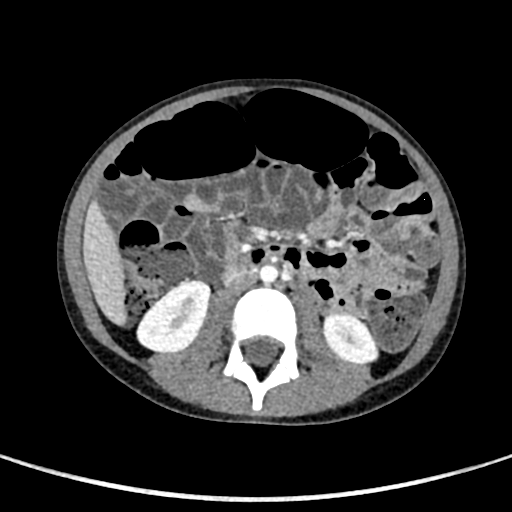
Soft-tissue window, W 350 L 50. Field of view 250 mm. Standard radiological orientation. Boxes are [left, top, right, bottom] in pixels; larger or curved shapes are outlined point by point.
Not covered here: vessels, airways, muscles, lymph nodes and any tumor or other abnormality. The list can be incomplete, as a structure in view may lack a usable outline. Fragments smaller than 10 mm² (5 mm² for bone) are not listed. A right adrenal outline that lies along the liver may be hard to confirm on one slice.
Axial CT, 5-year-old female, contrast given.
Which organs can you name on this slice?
Liver, duodenum, small intestine, large intestine, right kidney and left kidney.
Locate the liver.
Outline 93,199 97,201 113,236 123,275 125,321 121,325 113,321 99,305 85,269 83,258 84,225.
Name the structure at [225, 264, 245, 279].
Duodenum.
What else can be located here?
Small intestine: outline 379,131 395,137 431,194 434,215 430,227 439,238 440,254 437,263 428,270 426,288 395,292 384,285 377,285 364,297 359,315 347,312 323,315 308,292 289,286 289,271 276,254 259,266 236,262 226,269 218,282 205,281 195,274 195,259 189,245 180,238 163,240 159,225 147,217 126,219 116,238 94,195 102,170 129,140 137,162 148,176 169,182 198,182 239,172 260,157 312,173 333,172 362,155 371,136
Large intestine: outline 132,218 144,218 154,223 159,228 163,242 184,242 193,260 193,268 186,278 164,292 134,318 130,318 126,311 125,278 118,248 119,233 124,224; outline 268,87 302,90 357,114 369,128 362,153 326,172 312,171 265,155 259,155 236,171 190,180 160,179 142,167 133,137 143,126 198,102 219,100 234,103; outline 378,287 387,288 395,294 420,292 426,298 425,314 417,332 407,346 397,352 388,352 379,346 366,317 364,301
Right kidney: outline 189,281 203,282 209,288 205,315 193,339 185,347 174,351 159,351 142,344 138,339 137,330 143,317 163,296
Left kidney: [324, 314, 377, 363]
Skeleton: outline 260,288 269,288 283,294 293,308 296,330 295,366 298,375 269,388 263,395 261,407 255,410 252,407 253,399 248,385 232,374 226,375 224,370 236,339 233,329 236,306 248,292 with a hole 255,334 270,335 285,345 280,362 262,383 256,380 251,368 242,360 237,345 240,339
Outer skin contour: outline 231,79 315,84 372,104 424,150 445,180 455,202 463,231 466,264 463,300 452,337 435,367 418,385 369,413 318,425 229,423 190,417 150,401 111,375 83,345 67,315 58,281 57,234 66,198 84,165 112,134 152,106 193,88